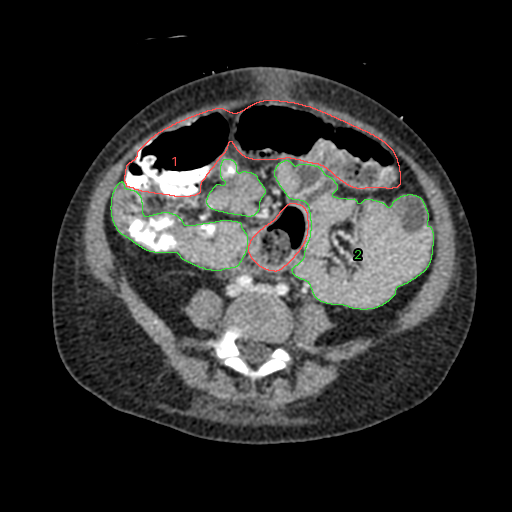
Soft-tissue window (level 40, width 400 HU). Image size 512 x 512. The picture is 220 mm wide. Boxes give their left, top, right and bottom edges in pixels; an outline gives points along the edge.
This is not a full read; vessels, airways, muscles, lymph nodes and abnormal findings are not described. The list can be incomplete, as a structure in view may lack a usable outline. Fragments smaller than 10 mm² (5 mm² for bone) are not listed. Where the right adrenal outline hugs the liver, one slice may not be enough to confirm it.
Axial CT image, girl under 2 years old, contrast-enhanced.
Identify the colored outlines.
1: large intestine
2: small intestine
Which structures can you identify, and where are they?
[{"structure": "small intestine", "location": ["outline (121, 181) (125, 188) (140, 195) (145, 216) (169, 212) (177, 215) (185, 225) (220, 220) (240, 222) (247, 235) (247, 248) (239, 264) (221, 270) (205, 269) (182, 259) (176, 252) (146, 250) (121, 234) (114, 225) (110, 209) (112, 193)", "outline (223, 159) (233, 160) (236, 164) (236, 170) (239, 173) (246, 171) (255, 174) (264, 187) (265, 193) (259, 202) (259, 209) (254, 215) (246, 216) (227, 213) (212, 209) (207, 205) (206, 199) (212, 188) (216, 184) (223, 185) (225, 183) (220, 176) (220, 165)", "outline (284, 160) (295, 166) (310, 164) (321, 168) (337, 184) (332, 195) (338, 198) (354, 198) (358, 203) (372, 199) (389, 207) (403, 195) (420, 197) (428, 213) (427, 225) (433, 232) (432, 254) (426, 269) (398, 286) (388, 301) (374, 308) (352, 308) (317, 299) (308, 282) (295, 276) (291, 270) (304, 256) (311, 221) (308, 205) (302, 200) (289, 198) (274, 176) (276, 166)"]},
{"structure": "large intestine", "location": ["outline (263, 100) (310, 106) (378, 137) (397, 158) (400, 184) (392, 188) (352, 187) (317, 163) (289, 157) (248, 158) (230, 141) (201, 182) (200, 192) (195, 195) (174, 196) (126, 186) (126, 165) (158, 132) (207, 110) (223, 108) (236, 113)", "outline (289, 203) (300, 204) (307, 212) (308, 229) (305, 241) (294, 257) (281, 269) (276, 271) (265, 269) (251, 258) (248, 252) (248, 245) (252, 237) (272, 221)"]},
{"structure": "skeleton", "location": ["outline (228, 331) (235, 331) (238, 334) (233, 341) (238, 351) (238, 354) (236, 356) (243, 362) (249, 373) (257, 372) (265, 363) (273, 358) (272, 354) (277, 349) (283, 350) (289, 358) (284, 363) (285, 365) (282, 368) (264, 375) (251, 375) (249, 373) (239, 371) (226, 364) (226, 359) (224, 357) (221, 358) (217, 354) (216, 345) (222, 341)"]},
{"structure": "outer skin contour", "location": ["outline (256, 66) (300, 70) (335, 80) (393, 112) (421, 138) (443, 167) (461, 202) (473, 239) (477, 272) (474, 310) (465, 340) (446, 376) (416, 406) (344, 435) (279, 444) (238, 444) (189, 435) (125, 413) (100, 400) (70, 374) (56, 346) (51, 305) (56, 241) (68, 204) (96, 156) (125, 123) (167, 92) (213, 73)"]}]